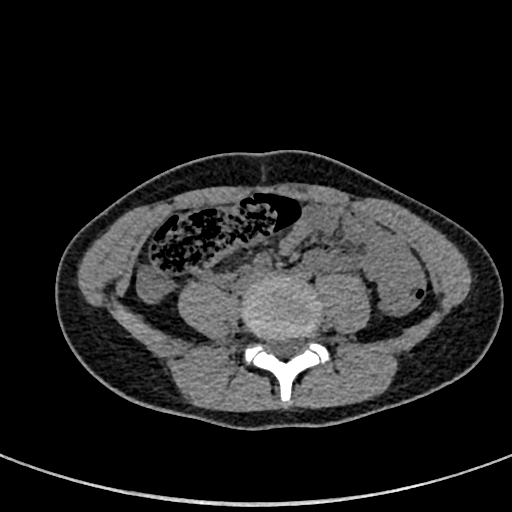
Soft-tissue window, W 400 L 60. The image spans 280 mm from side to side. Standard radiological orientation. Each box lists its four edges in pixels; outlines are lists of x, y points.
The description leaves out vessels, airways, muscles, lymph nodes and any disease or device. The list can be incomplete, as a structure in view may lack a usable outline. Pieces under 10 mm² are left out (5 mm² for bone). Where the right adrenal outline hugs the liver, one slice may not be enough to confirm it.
Transverse CT slice, girl aged 13.
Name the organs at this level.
Large intestine and small intestine.
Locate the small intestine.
Outline (262, 251) (270, 252) (272, 254) (272, 264) (271, 267) (268, 269) (243, 273) (224, 285) (215, 285) (195, 276) (195, 274) (197, 273) (212, 270) (216, 272) (234, 270) (247, 263) (256, 253); outline (315, 203) (348, 208) (397, 234) (424, 268) (423, 282) (407, 293) (381, 296) (377, 287) (359, 271) (325, 271) (304, 265) (301, 261) (307, 250) (329, 250) (337, 243) (332, 236) (319, 231) (308, 236) (289, 254) (280, 254) (280, 241) (309, 215).
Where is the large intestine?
Outline (256, 191) (301, 200) (305, 208) (303, 215) (278, 235) (255, 245) (238, 247) (213, 266) (186, 274) (173, 292) (159, 303) (148, 304) (138, 297) (137, 270) (146, 260) (152, 234) (165, 218) (173, 212) (230, 205); outline (418, 288) (424, 288) (427, 292) (426, 295) (423, 300) (407, 314) (400, 317) (391, 317) (382, 314) (378, 309) (378, 303) (381, 300) (387, 298) (408, 296).
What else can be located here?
Skeleton: outline (311, 344) (318, 344) (322, 346) (327, 352) (327, 359) (323, 362) (320, 360) (318, 363) (299, 371) (291, 382) (289, 399) (285, 401) (281, 398) (280, 383) (277, 377) (270, 370) (256, 365) (252, 358) (249, 361) (246, 359) (247, 349) (260, 346) (261, 352) (263, 351) (270, 354) (280, 362) (286, 364) (308, 350)
Outer skin contour: outline (274, 150) (314, 152) (356, 168) (445, 215) (482, 244) (499, 274) (503, 308) (491, 345) (469, 372) (421, 398) (348, 422) (323, 427) (242, 430) (143, 407) (114, 393) (84, 368) (64, 338) (55, 303) (60, 259) (77, 232) (124, 194) (170, 168) (214, 154)